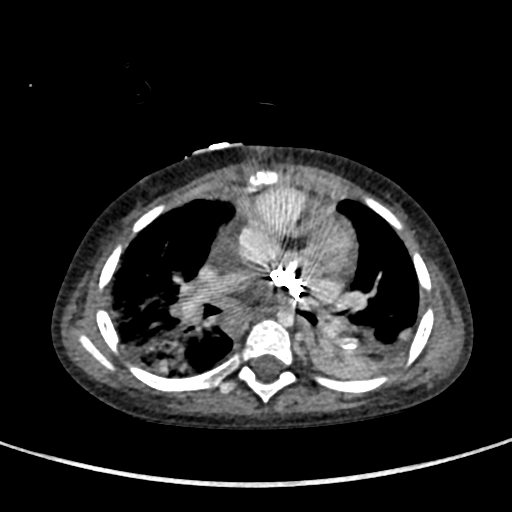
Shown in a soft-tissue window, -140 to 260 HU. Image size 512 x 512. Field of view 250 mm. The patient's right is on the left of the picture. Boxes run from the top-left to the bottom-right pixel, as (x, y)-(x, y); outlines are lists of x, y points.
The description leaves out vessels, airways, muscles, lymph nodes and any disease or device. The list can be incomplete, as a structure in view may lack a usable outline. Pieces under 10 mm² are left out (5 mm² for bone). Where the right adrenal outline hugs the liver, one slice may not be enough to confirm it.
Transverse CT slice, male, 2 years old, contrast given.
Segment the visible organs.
| Structure | Location |
|---|---|
| Right lung | outline (195, 199) (224, 202) (232, 209) (231, 217) (219, 230) (196, 275) (188, 280) (178, 275) (173, 278) (177, 298) (169, 307) (169, 313) (176, 320) (175, 324) (144, 339) (126, 340) (120, 331) (112, 294) (124, 252) (130, 242) (159, 216); (185, 327)-(232, 371); 25.7 cm² |
| Esophagus | (234, 317)-(247, 337) |
| Heart | outline (273, 187) (296, 188) (323, 201) (342, 215) (354, 231) (357, 260) (352, 280) (347, 289) (327, 305) (318, 308) (283, 305) (259, 292) (244, 272) (238, 251) (242, 212) (255, 194); 27.6 cm² |
| Spinal canal | (256, 355)-(279, 379) |
| Left lung | outline (345, 200) (367, 207) (389, 225) (405, 247) (415, 272) (418, 293) (415, 320) (389, 341) (380, 338) (371, 327) (356, 319) (357, 314) (368, 306) (375, 291) (353, 286) (359, 265) (360, 243) (353, 222) (338, 209); 14.9 cm² |
| Bones | outline (82, 336) (86, 337) (89, 340) (111, 365) (112, 368) (107, 367) (103, 364) (83, 345) (80, 340); outline (99, 311) (104, 311) (107, 314) (115, 331) (117, 342) (114, 351) (107, 344) (98, 327) (96, 315); (99, 247)-(120, 287); outline (235, 356) (237, 356) (237, 364) (235, 360) (231, 361) (225, 367) (211, 375) (206, 380) (207, 382) (209, 382) (208, 387) (199, 389) (180, 391) (160, 390) (143, 382) (135, 376) (130, 369) (133, 367) (156, 376) (168, 379) (181, 379) (193, 377) (208, 372) (227, 362); (133, 206)-(162, 231); outline (244, 367) (247, 367) (253, 373) (254, 378) (258, 383) (264, 385) (272, 384) (277, 381) (280, 375) (284, 372) (291, 373) (294, 379) (291, 382) (279, 388) (266, 401) (264, 401) (262, 397) (244, 379) (239, 376) (240, 372); (244, 320)-(291, 364); outline (382, 377) (385, 378) (385, 380) (379, 385) (372, 389) (362, 392) (348, 392) (337, 390) (320, 383) (317, 379) (324, 378) (338, 382) (348, 382) (372, 380); outline (368, 199) (376, 202) (388, 210) (401, 226) (398, 228) (390, 223) (367, 203) (366, 200); outline (428, 310) (431, 310) (433, 316) (432, 326) (429, 335) (420, 352) (411, 362) (408, 363) (411, 345) (418, 330) (421, 319); (413, 254)-(430, 289) |
| Skin surface | outline (244, 144) (297, 146) (344, 156) (392, 180) (427, 213) (451, 253) (467, 295) (473, 325) (467, 362) (448, 387) (420, 405) (363, 421) (295, 429) (206, 429) (154, 423) (117, 411) (89, 393) (64, 368) (52, 341) (52, 313) (66, 271) (92, 223) (111, 202) (145, 176) (187, 156) |